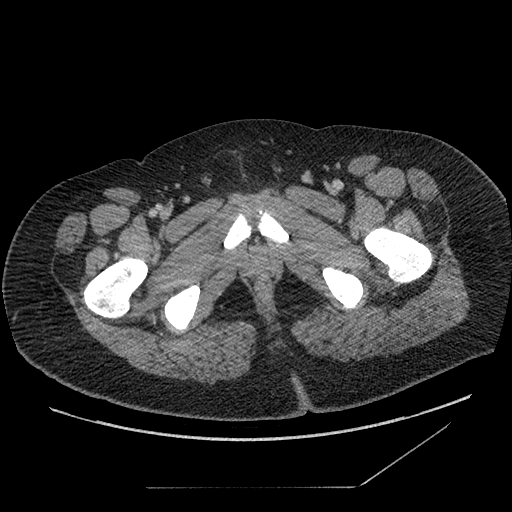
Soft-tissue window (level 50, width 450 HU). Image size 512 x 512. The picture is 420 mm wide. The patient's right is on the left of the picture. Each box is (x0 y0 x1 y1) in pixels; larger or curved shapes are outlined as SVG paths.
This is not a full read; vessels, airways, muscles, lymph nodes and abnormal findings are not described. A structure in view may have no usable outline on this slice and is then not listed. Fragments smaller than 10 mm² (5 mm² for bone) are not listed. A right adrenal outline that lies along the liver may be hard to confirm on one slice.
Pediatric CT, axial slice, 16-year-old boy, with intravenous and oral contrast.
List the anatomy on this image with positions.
Right proximal femur: (85 258 148 318)
Prostate: (243 244 281 278)
Left proximal femur: (364 227 431 283)
Other bones: (164 286 199 329); outline M240 215L243 216L249 226V234L235 246L227 248L224 245V240L232 225Z; (259 213 287 242); (323 268 362 307)
Skin surface: outline M247 118L285 120L312 128L351 124L406 130L441 140L471 159L501 192L510 221V290L492 349L441 375L367 405L250 423H217L134 411L79 393L30 364L20 352L12 332L1 291V270L12 237L31 206L47 190L64 180L116 160L141 158L159 146L201 128Z